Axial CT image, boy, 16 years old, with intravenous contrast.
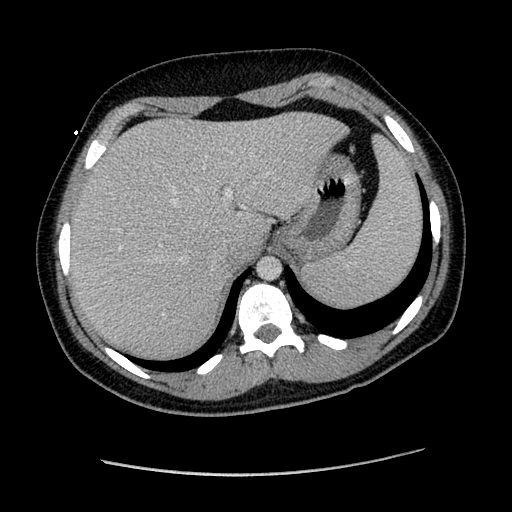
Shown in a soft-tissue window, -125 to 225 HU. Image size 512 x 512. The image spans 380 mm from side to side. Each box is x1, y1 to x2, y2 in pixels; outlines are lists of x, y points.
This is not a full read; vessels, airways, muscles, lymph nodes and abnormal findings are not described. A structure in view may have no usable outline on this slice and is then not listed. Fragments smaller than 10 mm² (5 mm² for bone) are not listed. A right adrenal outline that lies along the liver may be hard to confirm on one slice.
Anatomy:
Spinal canal at x1=257 y1=324 x2=278 y2=341. Right lung: outline [242, 276, 243, 280, 237, 294, 235, 312, 229, 328, 219, 346, 202, 363, 182, 371, 163, 371, 159, 369, 151, 369, 140, 363, 140, 361, 143, 360, 148, 362, 169, 362, 171, 360, 179, 360, 190, 356, 200, 349, 216, 331, 226, 307, 226, 302, 230, 295, 232, 286]. Left lung: outline [426, 210, 431, 234, 431, 259, 427, 274, 419, 290, 405, 308, 382, 327, 354, 337, 338, 337, 317, 327, 294, 302, 286, 282, 286, 269, 292, 272, 308, 296, 335, 310, 353, 310, 391, 294, 407, 278, 416, 263, 422, 245]. Liver at outline [292, 111, 334, 118, 345, 124, 348, 130, 326, 154, 308, 203, 299, 211, 274, 221, 259, 254, 236, 273, 219, 319, 208, 337, 185, 355, 163, 359, 140, 357, 111, 344, 92, 323, 78, 298, 71, 261, 72, 234, 80, 199, 111, 144, 130, 128, 150, 120, 251, 121]. Spleen at outline [375, 134, 390, 142, 415, 182, 421, 205, 419, 245, 405, 274, 381, 295, 361, 305, 336, 307, 312, 295, 303, 285, 300, 273, 307, 263, 328, 258, 346, 248, 366, 222, 380, 187, 380, 170, 372, 142]. The stomach is at outline [333, 152, 345, 157, 357, 174, 361, 192, 359, 215, 343, 247, 305, 261, 290, 249, 273, 244, 271, 234, 279, 222, 309, 205, 324, 161]. The bones are at x1=58 y1=224 x2=70 y2=272; outline [95, 140, 100, 145, 104, 146, 105, 149, 90, 167, 86, 167, 86, 156, 90, 146]; outline [107, 348, 122, 355, 148, 377, 144, 378, 132, 373, 120, 365, 107, 353]; outline [216, 355, 221, 356, 220, 360, 208, 372, 204, 374, 199, 373, 198, 369]; outline [258, 284, 272, 286, 284, 296, 291, 312, 289, 325, 293, 333, 303, 342, 302, 351, 293, 344, 280, 346, 270, 356, 261, 350, 246, 352, 240, 350, 246, 342, 238, 318, 240, 303, 244, 294] with a hole [268, 322, 278, 326, 282, 332, 271, 343, 267, 344, 255, 338, 252, 334, 260, 325]; x1=318 y1=335 x2=345 y2=350; outline [387, 116, 394, 120, 405, 132, 411, 142, 413, 148, 412, 151, 406, 149, 396, 139, 386, 122]; outline [419, 297, 421, 298, 421, 304, 415, 315, 399, 331, 394, 333, 394, 330, 405, 311]; x1=430 y1=203 x2=440 y2=241. Skin surface: outline [272, 48, 317, 48, 347, 56, 402, 104, 437, 143, 457, 181, 465, 221, 465, 263, 457, 309, 449, 327, 435, 342, 374, 381, 339, 395, 292, 407, 221, 417, 178, 415, 142, 407, 83, 375, 58, 342, 36, 269, 36, 238, 44, 204, 90, 110, 115, 83, 143, 68, 175, 58].